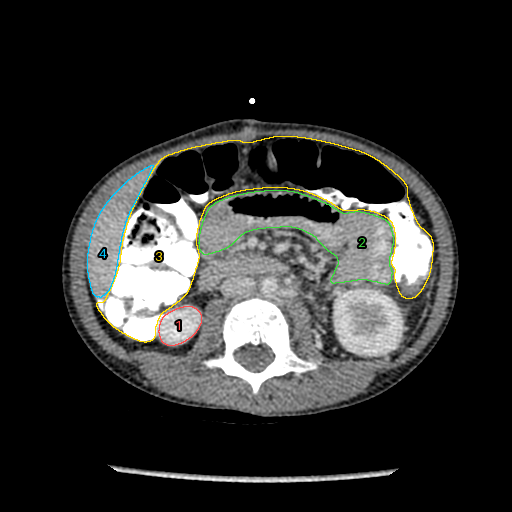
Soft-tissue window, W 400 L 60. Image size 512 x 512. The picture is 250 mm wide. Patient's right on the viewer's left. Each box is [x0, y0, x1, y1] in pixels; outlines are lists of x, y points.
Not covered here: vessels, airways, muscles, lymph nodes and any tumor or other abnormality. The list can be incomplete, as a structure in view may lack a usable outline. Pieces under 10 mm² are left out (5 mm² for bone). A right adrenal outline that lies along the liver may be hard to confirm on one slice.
CT, axial slice, boy aged 6, IV and oral contrast given.
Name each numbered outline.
1: right kidney
2: small intestine
3: large intestine
4: liver
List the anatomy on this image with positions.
[{"structure": "liver", "location": ["outline 150,165 153,167 125,222 111,286 104,295 97,297 92,293 87,272 87,253 94,223 110,197 128,179"]},
{"structure": "large intestine", "location": ["outline 273,136 305,137 359,150 379,160 404,181 413,214 433,242 431,268 421,291 412,298 405,298 399,293 391,264 394,228 383,215 363,209 342,210 325,199 298,189 254,188 229,193 205,207 196,234 199,258 190,287 179,301 160,315 152,340 139,341 113,327 96,303 105,299 112,285 128,218 158,161 168,154 195,146 227,140 252,142"]},
{"structure": "right kidney", "location": ["[158, 306, 201, 345]"]},
{"structure": "duodenum", "location": ["outline 259,257 267,257 280,262 288,266 291,271 287,274 228,275 222,277 216,288 210,292 201,292 198,289 197,281 199,274 206,266 215,262"]},
{"structure": "small intestine", "location": ["outline 264,190 294,191 325,202 343,213 360,211 385,219 393,235 389,257 390,282 358,279 332,283 330,279 338,263 336,256 311,234 290,226 253,229 228,247 203,254 198,242 208,208 230,196"]},
{"structure": "left kidney", "location": ["outline 355,288 371,289 385,294 399,309 405,330 401,342 392,351 380,355 357,353 345,347 336,336 332,325 335,298 339,293"]},
{"structure": "skeleton", "location": ["outline 254,298 275,305 287,325 290,350 300,360 315,365 313,369 299,373 288,371 282,375 272,376 264,380 255,392 251,384 241,377 228,375 221,367 209,366 206,363 222,358 226,354 223,329 226,317 232,308 236,304 with a hole 260,338 276,356 263,371 254,373 236,362 231,352 245,342 251,341 256,344"]},
{"structure": "outer skin contour", "location": ["outline 240,118 321,126 366,140 412,166 433,187 451,219 457,241 459,277 449,320 433,348 410,373 366,401 342,409 295,417 258,417 180,405 151,395 113,373 86,346 70,318 62,287 62,256 70,223 90,189 115,166 143,150 212,124"]}]